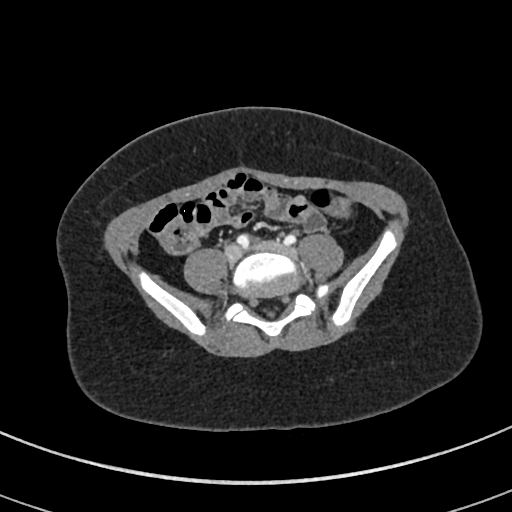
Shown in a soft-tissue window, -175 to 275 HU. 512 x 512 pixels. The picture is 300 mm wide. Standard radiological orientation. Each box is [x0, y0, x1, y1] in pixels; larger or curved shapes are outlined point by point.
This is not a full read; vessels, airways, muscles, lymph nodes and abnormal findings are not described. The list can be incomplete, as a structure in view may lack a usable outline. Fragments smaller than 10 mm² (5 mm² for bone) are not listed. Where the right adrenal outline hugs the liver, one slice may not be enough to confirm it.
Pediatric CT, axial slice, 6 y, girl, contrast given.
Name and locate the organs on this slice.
Large intestine: [146, 200, 200, 255]; [308, 188, 354, 220]
Small intestine: outline 237,172 246,172 292,197 303,195 307,203 327,220 327,225 320,230 305,233 302,230 303,225 299,222 281,221 265,216 264,201 257,199 239,201 228,209 233,217 251,209 255,214 247,225 238,229 228,224 219,225 200,237 195,227 198,202 207,191; [248, 234, 260, 243]
Bones: outline 142,273 144,273 163,290 186,305 204,326 204,332 200,335 190,331 167,308 148,293 142,287 141,284 140,274; outline 300,294 307,296 313,302 314,308 309,314 295,317 286,323 276,335 269,335 256,325 246,322 235,321 232,316 229,319 226,317 228,309 232,305 238,303 249,315 256,319 270,323 277,322 287,317 293,311 296,304 296,297; [234, 253, 293, 287]; [318, 286, 327, 296]; outline 387,231 391,232 393,235 396,243 394,248 382,260 364,286 355,301 349,319 341,325 337,325 332,318 340,304 341,296 345,286 370,260
Skin surface: outline 241,106 292,108 331,118 402,150 432,177 471,265 482,311 482,332 477,349 466,367 453,379 404,407 369,419 330,427 245,432 191,431 132,421 103,409 82,391 68,362 66,293 56,250 58,225 68,202 108,157 138,136 188,116